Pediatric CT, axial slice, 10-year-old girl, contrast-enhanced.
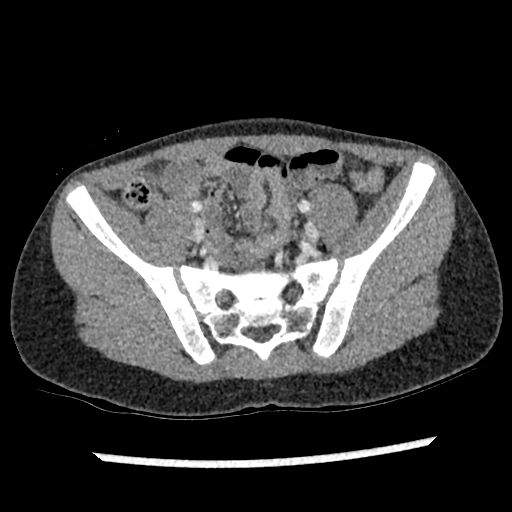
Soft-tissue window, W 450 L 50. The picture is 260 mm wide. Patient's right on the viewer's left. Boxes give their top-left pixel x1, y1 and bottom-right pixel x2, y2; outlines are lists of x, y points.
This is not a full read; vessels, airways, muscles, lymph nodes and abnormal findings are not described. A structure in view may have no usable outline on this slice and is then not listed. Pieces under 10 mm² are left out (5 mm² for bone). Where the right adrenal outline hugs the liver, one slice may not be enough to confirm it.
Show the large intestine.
At x1=121 y1=177 x2=161 y2=211; x1=348 y1=164 x2=384 y2=193.
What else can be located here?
Small intestine: outline [234, 144, 273, 153, 334, 148, 354, 154, 364, 168, 344, 169, 319, 185, 302, 191, 295, 206, 290, 240, 277, 249, 263, 266, 236, 271, 211, 254, 203, 218, 204, 203, 210, 190, 222, 188, 222, 221, 226, 234, 230, 237, 253, 235, 242, 224, 240, 203, 232, 184, 223, 177, 212, 176, 198, 184, 200, 196, 196, 199, 158, 199, 146, 175, 163, 162, 203, 160] with a hole [265, 179, 270, 184, 272, 199, 262, 212, 260, 210, 267, 202, 263, 192]
Skeleton: outline [82, 185, 112, 231, 130, 251, 148, 264, 173, 269, 178, 289, 193, 308, 203, 336, 214, 354, 211, 361, 200, 364, 187, 352, 159, 299, 146, 281, 104, 245, 68, 203, 68, 194]; outline [332, 258, 338, 264, 337, 272, 324, 297, 316, 303, 315, 324, 304, 336, 277, 344, 266, 359, 249, 347, 221, 343, 216, 339, 204, 321, 207, 315, 196, 309, 189, 292, 183, 287, 179, 271, 184, 265, 231, 276, 261, 272, 283, 275, 293, 273, 300, 264] with a hole [291, 278, 301, 284, 304, 292, 293, 306, 284, 306, 279, 294] with a hole [222, 289, 229, 289, 238, 300, 227, 311, 221, 310, 214, 300] with a hole [266, 323, 281, 326, 280, 331, 267, 342, 255, 342, 241, 333, 248, 325]; outline [416, 162, 430, 165, 435, 172, 424, 198, 410, 220, 378, 254, 367, 270, 339, 345, 329, 356, 319, 355, 313, 346, 320, 331, 326, 304, 339, 283, 344, 260, 366, 250, 384, 231, 399, 206]
Outer skin contour: outline [249, 117, 300, 119, 406, 140, 431, 150, 445, 161, 485, 226, 502, 286, 499, 330, 492, 346, 478, 362, 462, 373, 425, 389, 374, 405, 311, 409, 260, 407, 224, 417, 201, 419, 160, 418, 136, 413, 53, 385, 26, 364, 11, 326, 12, 284, 24, 244, 60, 182, 84, 164, 142, 142, 201, 124]